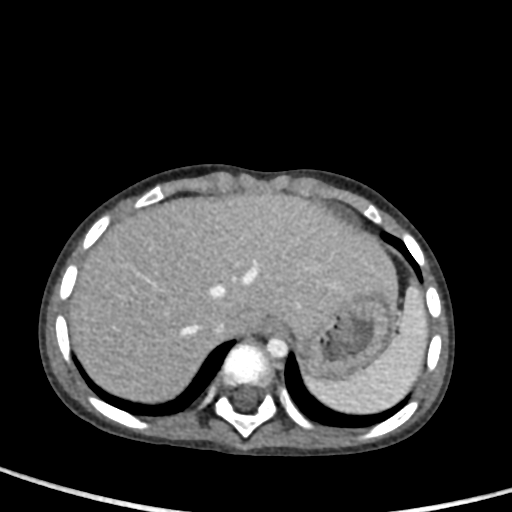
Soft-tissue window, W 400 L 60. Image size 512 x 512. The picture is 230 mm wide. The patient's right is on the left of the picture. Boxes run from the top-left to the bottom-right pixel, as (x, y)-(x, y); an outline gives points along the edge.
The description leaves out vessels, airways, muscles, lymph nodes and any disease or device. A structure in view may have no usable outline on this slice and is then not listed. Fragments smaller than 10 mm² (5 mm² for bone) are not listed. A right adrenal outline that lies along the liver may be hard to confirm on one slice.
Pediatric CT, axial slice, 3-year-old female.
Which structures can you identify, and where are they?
| Structure | Location |
|---|---|
| Liver | outline (260, 193) (286, 194) (312, 202) (380, 246) (395, 269) (397, 306) (394, 313) (383, 297) (375, 293) (363, 294) (299, 340) (282, 318) (265, 315) (257, 320) (251, 333) (234, 335) (215, 344) (184, 387) (163, 401) (130, 399) (97, 383) (76, 354) (70, 325) (70, 304) (81, 267) (99, 239) (125, 218) (167, 202) |
| Right lung | outline (223, 344) (229, 344) (229, 346) (212, 377) (205, 386) (184, 407) (180, 409) (163, 412) (130, 410) (110, 402) (102, 394) (103, 393) (112, 398) (120, 400) (124, 404) (127, 403) (132, 406) (142, 406) (147, 409) (154, 408) (158, 410) (160, 407) (166, 406) (177, 400) (191, 386) (210, 355) |
| Spinal canal | (232, 385)-(260, 410) |
| Esophagus | (256, 317)-(285, 337) |
| Left lung | outline (290, 357) (292, 357) (295, 361) (299, 378) (307, 393) (307, 397) (312, 398) (321, 406) (322, 414) (324, 414) (327, 410) (346, 417) (358, 417) (365, 419) (369, 416) (378, 416) (384, 413) (389, 413) (378, 420) (361, 425) (336, 425) (312, 418) (301, 409) (286, 384) (286, 365); outline (385, 235) (388, 235) (398, 240) (406, 249) (408, 258) (396, 246) (387, 241) (384, 237) |
| Stomach | outline (364, 296) (380, 298) (389, 309) (391, 334) (385, 347) (370, 362) (348, 375) (335, 378) (311, 375) (302, 358) (302, 344) (348, 305) |
| Spleen | outline (411, 279) (423, 298) (428, 335) (423, 361) (410, 390) (396, 404) (374, 413) (347, 413) (320, 401) (309, 390) (304, 376) (338, 380) (356, 374) (374, 361) (398, 329) (406, 288) |
| Bones | (56, 318)-(69, 355); (60, 267)-(76, 297); (84, 218)-(107, 246); outline (93, 399) (99, 400) (129, 414) (138, 420) (142, 424) (142, 426) (131, 427) (108, 417) (94, 406) (92, 403); (137, 188)-(162, 205); (201, 389)-(213, 406); outline (267, 397) (271, 399) (274, 405) (273, 413) (246, 435) (242, 434) (232, 423) (219, 414) (216, 409) (217, 402) (223, 398) (228, 402) (231, 408) (236, 413) (246, 416) (252, 416) (258, 411) (260, 406); (225, 346)-(264, 381); outline (284, 394) (287, 396) (291, 404) (307, 423) (306, 426) (298, 423) (290, 415) (284, 401); (366, 207)-(378, 220); outline (411, 403) (415, 404) (415, 409) (410, 416) (401, 424) (380, 435) (371, 436) (369, 434) (379, 424) (392, 417); (404, 236)-(423, 263); (426, 289)-(439, 315); (428, 337)-(440, 367) |
| Skin surface | outline (197, 164) (332, 172) (373, 189) (409, 221) (431, 251) (443, 275) (454, 325) (454, 355) (449, 382) (439, 405) (421, 427) (391, 445) (348, 457) (241, 459) (210, 451) (134, 443) (92, 425) (61, 400) (42, 364) (38, 324) (44, 289) (62, 248) (85, 218) (117, 193) (154, 174) |